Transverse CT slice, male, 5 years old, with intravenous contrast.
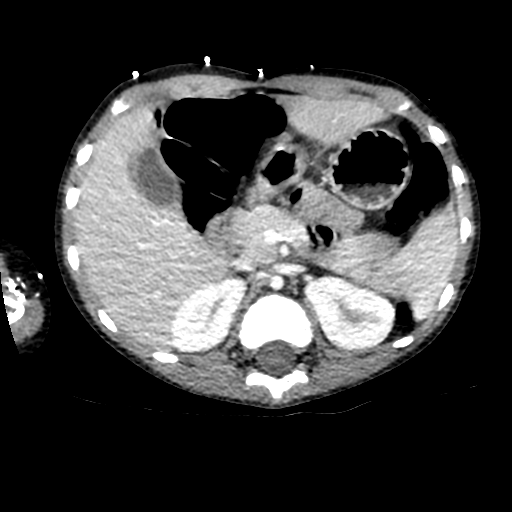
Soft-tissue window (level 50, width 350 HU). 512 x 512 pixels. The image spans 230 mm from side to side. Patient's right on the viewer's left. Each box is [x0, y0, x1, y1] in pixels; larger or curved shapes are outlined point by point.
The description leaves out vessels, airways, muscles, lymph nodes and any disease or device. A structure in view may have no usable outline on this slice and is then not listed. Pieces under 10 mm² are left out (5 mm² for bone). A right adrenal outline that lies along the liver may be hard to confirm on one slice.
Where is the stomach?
Outline 369,128 380,128 396,134 403,140 409,152 409,170 401,189 389,202 374,209 361,208 347,202 335,191 330,181 330,166 338,151 353,136.
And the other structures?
Liver: outline 149,103 152,103 149,116 157,134 157,143 135,145 126,154 123,172 128,188 152,208 167,210 178,207 189,231 207,244 225,250 231,258 224,275 198,287 176,309 170,325 171,349 137,339 109,315 88,279 77,230 80,191 96,149 123,117; outline 280,96 366,102 378,106 390,116 359,129 339,144 325,145 311,139 292,124 288,110 278,99
Gallbladder: [125, 145, 177, 208]
Small bowel: [151, 104, 163, 131]; outline 304,180 316,184 345,204 364,213 362,223 356,228 342,229 339,232 339,239 327,250 312,249 306,241 301,224 280,203 281,198 291,188
Large bowel: outline 244,91 265,94 274,99 287,115 286,124 279,136 267,142 249,172 242,177 233,202 214,215 205,230 199,233 186,223 179,201 178,181 160,152 162,115 172,101 181,97 228,96; outline 403,125 415,129 440,150 449,174 450,197 445,205 431,211 419,221 408,226 397,226 392,224 385,214 404,188 411,170 411,151 399,129; [392, 302, 413, 333]
Kidneys: outline 226,279 240,280 245,284 245,290 231,316 223,339 213,347 200,351 185,351 176,348 172,342 172,325 180,306 200,288; outline 324,277 339,278 378,294 390,302 394,312 393,322 386,336 378,344 365,349 345,349 328,338 305,292 305,286 309,282
Duodenum: outline 234,207 240,208 241,212 236,218 228,237 223,242 216,245 210,243 206,239 206,231 210,221 222,212; outline 279,143 294,143 305,149 307,153 305,171 295,183 284,187 270,198 249,207 246,203 246,190 254,184 258,168 265,156
Pancreas: outline 259,205 273,206 292,217 301,228 305,244 314,252 330,250 341,240 343,231 352,231 355,235 380,232 396,238 399,245 393,253 373,263 363,273 348,276 300,256 286,239 270,228 264,231 263,236 275,248 275,259 272,262 247,259 229,240 241,214
Vertebral canal: [257, 342, 295, 374]
Spleen: outline 448,206 453,209 456,225 455,256 435,301 426,315 418,320 410,302 365,285 358,278 396,253 426,220
Bone: [4, 296, 24, 322]; [66, 188, 80, 208]; [67, 246, 79, 269]; [77, 144, 92, 165]; [98, 310, 116, 331]; [112, 100, 128, 114]; [153, 351, 177, 362]; outline 270,295 288,300 303,310 310,323 309,328 311,331 310,340 305,345 298,346 280,338 266,341 255,348 249,348 242,343 239,334 245,314 259,299; outline 295,370 302,371 307,377 307,380 305,382 296,382 283,391 280,397 277,398 274,397 269,389 264,385 248,385 246,383 246,378 251,373 254,372 267,375 279,380 291,374; [393, 336, 412, 347]; [399, 102, 408, 110]; [428, 126, 445, 144]; [438, 284, 453, 309]; [452, 166, 465, 185]; [460, 217, 471, 242]
Body surface (skin): outline 1,240 13,243 26,252 51,285 52,300 48,328 40,343 30,349 22,347 16,340 1,305 3,301 0,282; outline 192,62 212,63 253,73 330,67 374,74 407,89 447,127 475,182 480,214 479,250 473,274 455,311 436,337 418,353 389,371 344,391 301,405 266,409 197,395 155,377 108,344 82,316 57,280 54,257 56,193 70,149 97,106 119,84 147,70